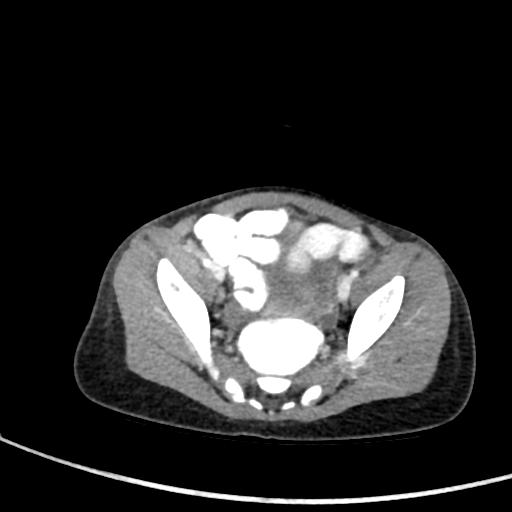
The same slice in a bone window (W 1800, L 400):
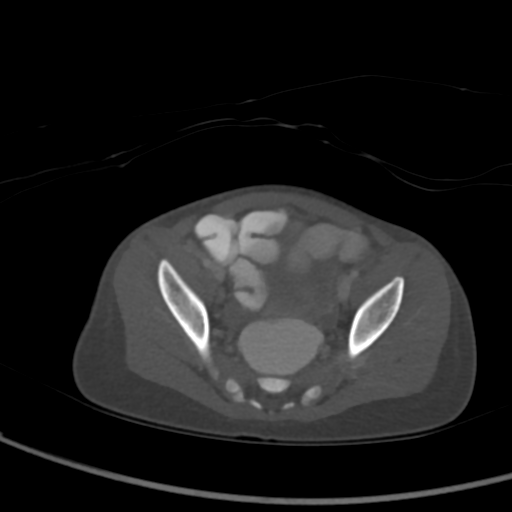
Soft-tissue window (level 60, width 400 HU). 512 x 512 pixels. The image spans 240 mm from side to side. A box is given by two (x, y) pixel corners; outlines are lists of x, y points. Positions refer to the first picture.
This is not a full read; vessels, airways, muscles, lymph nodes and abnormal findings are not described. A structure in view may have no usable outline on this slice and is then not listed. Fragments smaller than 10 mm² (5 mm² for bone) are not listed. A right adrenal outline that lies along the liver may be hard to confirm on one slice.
Pediatric CT, axial slice, 4-year-old female, with contrast.
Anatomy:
[{"structure": "small bowel", "location": ["outline (275, 208) (283, 208) (291, 218) (307, 224) (329, 222) (361, 232) (369, 240) (370, 251) (356, 263) (320, 258) (306, 273) (295, 273) (286, 269) (285, 260) (298, 237) (289, 230) (281, 231) (277, 239) (278, 256) (262, 269) (266, 289) (264, 303) (259, 310) (250, 312) (235, 298) (232, 276) (207, 253) (194, 233) (194, 226) (210, 213) (238, 221) (253, 210)"]},
{"structure": "gonad", "location": ["(225, 301)-(242, 327)"]},
{"structure": "rectum", "location": ["outline (274, 316) (307, 321) (316, 326) (324, 336) (321, 350) (294, 375) (259, 375) (249, 367) (237, 349) (237, 339) (245, 324) (255, 319)"]},
{"structure": "large bowel", "location": ["(260, 306)-(292, 315)"]},
{"structure": "bladder", "location": ["outline (285, 231) (296, 237) (283, 259) (283, 267) (288, 273) (306, 275) (313, 265) (319, 261) (331, 261) (337, 264) (330, 298) (325, 305) (275, 307) (270, 303) (265, 270) (279, 259) (281, 254) (280, 237)"]},
{"structure": "uterus with cervix", "location": ["(294, 309)-(316, 321)"]},
{"structure": "bone", "location": ["outline (163, 258) (166, 258) (171, 263) (205, 305) (210, 330) (209, 359) (206, 359) (196, 351) (194, 345) (186, 337) (162, 299) (157, 283) (157, 268)", "(225, 378)-(244, 402)", "(250, 400)-(261, 409)", "(257, 378)-(290, 393)", "(283, 402)-(293, 409)", "(302, 385)-(321, 405)", "outline (397, 275) (403, 277) (404, 289) (400, 307) (395, 317) (385, 331) (368, 348) (350, 357) (347, 354) (348, 334) (357, 309) (366, 298)"]},
{"structure": "body surface (skin)", "location": ["outline (262, 185) (292, 186) (329, 196) (418, 235) (442, 256) (467, 300) (476, 355) (470, 395) (452, 419) (415, 433) (338, 444) (297, 445) (251, 437) (217, 438) (165, 427) (112, 411) (84, 394) (74, 374) (74, 355) (104, 269) (118, 246) (137, 228) (166, 212) (223, 192)"]}]